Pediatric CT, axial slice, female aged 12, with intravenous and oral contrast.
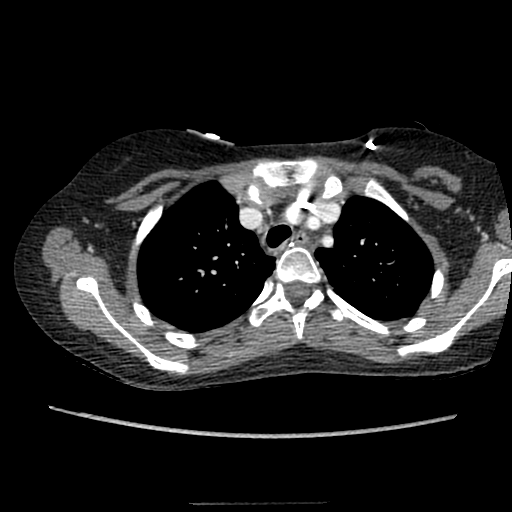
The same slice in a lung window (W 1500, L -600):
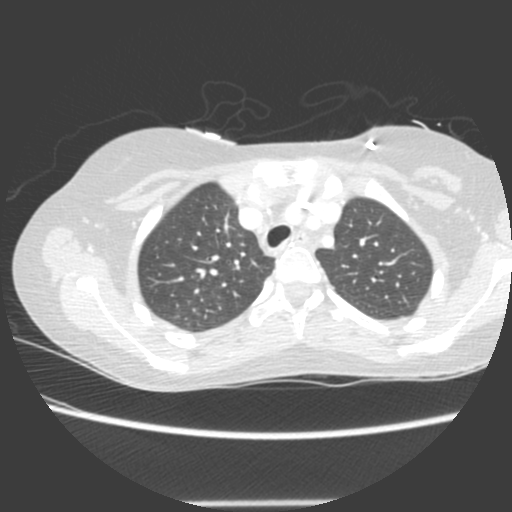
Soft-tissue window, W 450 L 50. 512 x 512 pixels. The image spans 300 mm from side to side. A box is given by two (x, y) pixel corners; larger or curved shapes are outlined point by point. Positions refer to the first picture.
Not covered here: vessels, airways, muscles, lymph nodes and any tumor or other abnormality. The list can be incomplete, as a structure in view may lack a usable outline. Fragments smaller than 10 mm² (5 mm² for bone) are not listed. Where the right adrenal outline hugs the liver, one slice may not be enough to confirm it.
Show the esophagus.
At (286, 232)-(307, 248).
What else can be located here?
Right breast: outline (158, 130) (179, 131) (219, 142) (229, 147) (229, 154) (220, 161) (198, 169) (163, 168) (153, 171) (106, 198) (86, 197) (72, 187) (72, 179) (106, 146) (126, 136)
Right lung: outline (206, 182) (216, 182) (232, 198) (237, 207) (237, 221) (255, 235) (263, 253) (273, 259) (273, 268) (257, 296) (236, 317) (203, 331) (190, 331) (159, 317) (146, 304) (138, 281) (138, 256) (147, 236) (164, 215) (191, 190) with a hole (198, 267) (206, 271) (202, 278) (195, 270); (268, 226)-(289, 247)
Spinal canal: (285, 282)-(309, 304)
Left lung: outline (356, 197) (369, 198) (386, 206) (414, 232) (429, 253) (433, 269) (431, 281) (410, 315) (395, 319) (377, 319) (367, 315) (336, 292) (316, 258) (319, 248) (334, 247) (334, 227) (345, 204)
Left breast: outline (378, 128) (429, 132) (481, 156) (495, 166) (502, 189) (501, 201) (498, 203) (485, 199) (444, 167) (424, 165) (401, 172) (386, 163) (351, 160) (342, 155) (341, 149) (345, 141)
Bones: outline (82, 277) (92, 277) (96, 281) (98, 294) (109, 314) (140, 345) (155, 356) (165, 360) (184, 364) (187, 366) (185, 371) (181, 372) (176, 370) (160, 369) (154, 367) (148, 361) (145, 354) (131, 340) (116, 328) (105, 316) (94, 296) (90, 292) (79, 289) (77, 287) (76, 282) (78, 279); (134, 303)-(152, 325); outline (159, 207) (161, 207) (160, 216) (143, 238) (138, 243) (136, 243) (138, 230) (144, 218) (150, 212); (166, 332)-(194, 348); outline (270, 282) (272, 283) (272, 289) (267, 297) (260, 303) (263, 304) (266, 302) (276, 292) (276, 286) (280, 284) (283, 288) (284, 297) (288, 301) (290, 308) (292, 310) (289, 311) (284, 308) (275, 310) (266, 316) (258, 326) (255, 326) (250, 322) (249, 319) (254, 308) (253, 304) (262, 292) (265, 284) (268, 284); outline (305, 160) (312, 160) (316, 164) (315, 171) (310, 178) (310, 184) (307, 185) (301, 182) (295, 182) (295, 174) (300, 173) (298, 171) (297, 163) (289, 166) (284, 163) (281, 165) (280, 171) (283, 172) (282, 175) (287, 179) (286, 185) (276, 185) (272, 187) (269, 186) (261, 176) (254, 175) (254, 169) (261, 163) (302, 162); (276, 248)-(319, 283); (292, 313)-(305, 338); (304, 290)-(323, 308); (325, 176)-(341, 195); outline (329, 289) (365, 316) (385, 326) (387, 332) (383, 334) (374, 331) (360, 325) (348, 317) (343, 317) (340, 320) (335, 319) (332, 313) (339, 308) (328, 295); outline (371, 180) (380, 186) (405, 212) (407, 215) (407, 219) (399, 215) (382, 201) (366, 194) (366, 187) (368, 182); outline (500, 259) (510, 259) (510, 270) (499, 278) (493, 286) (488, 297) (464, 322) (447, 347) (435, 352) (420, 350) (408, 352) (403, 355) (399, 353) (398, 350) (401, 347) (409, 346) (434, 338) (445, 333) (458, 323) (481, 299) (488, 289) (493, 272) (493, 266); (404, 318)-(425, 332); (432, 271)-(443, 297)
Skin surface: outline (396, 126) (436, 132) (460, 142) (486, 160) (492, 160) (496, 166) (501, 191) (510, 210) (510, 302) (489, 357) (476, 369) (410, 379) (303, 372) (200, 389) (144, 389) (109, 377) (61, 347) (38, 326) (20, 298) (14, 280) (14, 257) (26, 227) (42, 205) (99, 150) (123, 136) (144, 130) (184, 130) (188, 127) (214, 132) (223, 139) (246, 146) (294, 145) (346, 140) (366, 134) (373, 127)